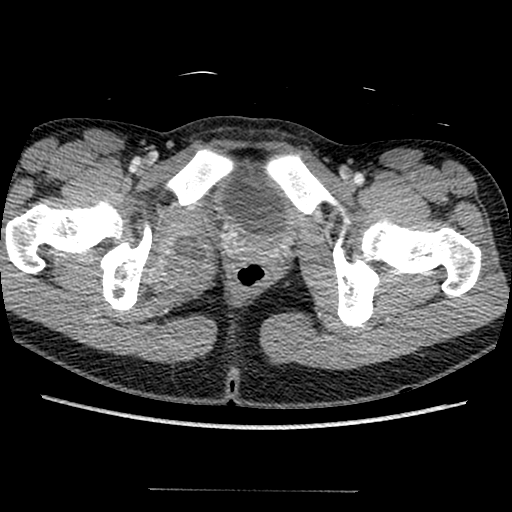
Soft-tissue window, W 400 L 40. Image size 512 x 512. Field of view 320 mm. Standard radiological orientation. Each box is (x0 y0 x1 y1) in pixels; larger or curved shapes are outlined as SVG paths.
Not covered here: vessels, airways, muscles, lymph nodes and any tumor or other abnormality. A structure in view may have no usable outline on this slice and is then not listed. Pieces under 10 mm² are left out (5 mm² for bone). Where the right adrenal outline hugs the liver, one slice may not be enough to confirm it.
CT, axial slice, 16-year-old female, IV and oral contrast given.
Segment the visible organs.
Urinary bladder: outline M247 163L261 166L286 196L293 215L292 228L287 236L275 240L250 237L234 228L221 214L216 202L220 184L236 167Z
Rectum: outline M249 260L258 261L263 264L268 271V277L242 303L239 305H235L232 302L230 289L232 275L239 264Z
Right proximal femur: outline M98 202L109 204L119 215L122 230L118 237L105 235L94 245L80 250H65L40 242L34 251L43 260L44 265L36 272H26L13 263L6 244V226L11 220L41 204L55 211L70 212L89 209Z
Left proximal femur: outline M380 221H391L419 233L450 230L465 238L480 251L479 271L475 281L464 292L452 294L441 287L447 277L443 265L407 272L381 258H368L363 253V240L370 227Z
Other bones: outline M146 226L149 228L152 237L148 256L142 267L136 300L128 309H116L112 307L103 294L102 280L104 271L101 267V260L109 251L123 242H126L132 249L137 247L143 238Z; outline M200 150H207L226 158L231 162L232 167L225 175L212 184L194 203L181 205L176 193L168 183Z; outline M285 156H297L310 173L327 190L336 203L334 204L323 199L316 205L311 213H304L299 210L267 169L271 161Z; outline M340 238V247L346 261L353 264L356 260H361L376 273L379 279L372 296V313L362 323V326L345 324L337 313L338 284L332 254Z; (393 269 400 273)
Skin surface: outline M214 116L286 120L344 144L409 138L437 140L470 154L494 179L510 213V298L493 346L474 361L419 387L373 401L316 409L191 405L149 399L87 379L23 346L12 331L1 298L0 229L10 184L32 133L40 125L60 118H97L169 130Z